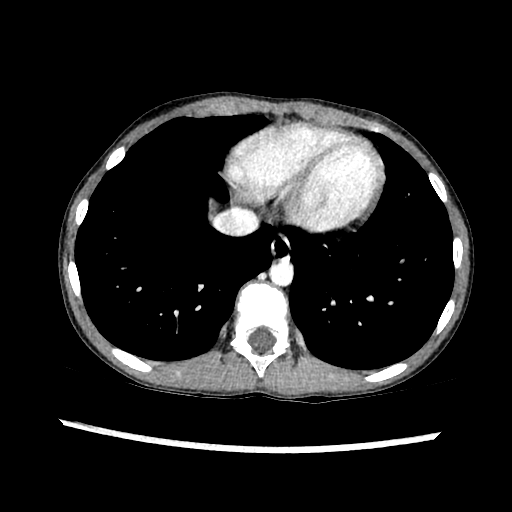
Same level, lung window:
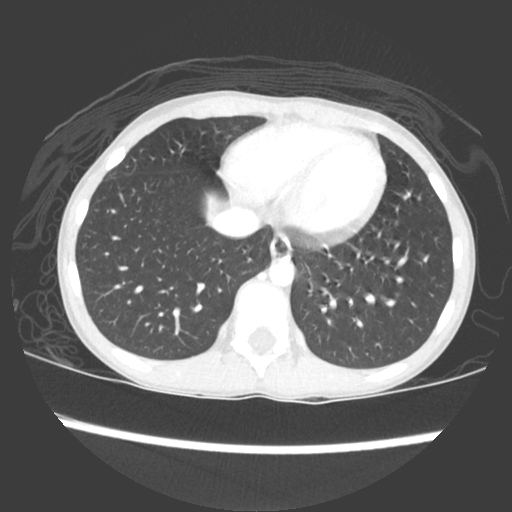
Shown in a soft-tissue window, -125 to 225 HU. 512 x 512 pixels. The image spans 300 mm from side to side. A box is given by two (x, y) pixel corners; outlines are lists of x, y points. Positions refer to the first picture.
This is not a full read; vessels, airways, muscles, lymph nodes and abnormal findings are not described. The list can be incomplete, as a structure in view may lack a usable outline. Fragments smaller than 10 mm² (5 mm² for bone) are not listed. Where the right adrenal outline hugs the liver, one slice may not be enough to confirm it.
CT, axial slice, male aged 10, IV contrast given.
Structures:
Right lung: outline (218, 116) (261, 116) (265, 121) (238, 137) (223, 152) (216, 174) (222, 181) (226, 197) (221, 199) (213, 193) (205, 196) (207, 225) (230, 238) (245, 238) (269, 225) (274, 231) (269, 243) (271, 262) (239, 286) (233, 308) (207, 350) (184, 359) (143, 357) (107, 339) (88, 314) (76, 265) (76, 237) (94, 191) (106, 173) (117, 166) (141, 138) (175, 118) with a hole (176, 308) (180, 311) (177, 333) (172, 313)
Liver: (209, 199)-(217, 219)
Heart: outline (298, 123) (353, 132) (368, 140) (378, 152) (384, 169) (383, 185) (372, 210) (356, 227) (336, 233) (309, 232) (259, 216) (239, 204) (230, 194) (224, 176) (224, 162) (229, 150) (240, 140) (264, 128)
Spinal canal: (249, 329)-(274, 350)
Esophagus: (270, 233)-(290, 260)
Left lung: outline (378, 134) (404, 150) (419, 165) (447, 213) (451, 227) (453, 285) (433, 330) (418, 349) (388, 365) (354, 369) (329, 363) (315, 355) (292, 316) (290, 288) (296, 268) (291, 259) (292, 246) (287, 229) (293, 228) (311, 236) (320, 247) (327, 249) (355, 234) (368, 221) (386, 183) (386, 166) (376, 139)
Bones: (67, 262)-(79, 295); (75, 199)-(87, 224); (106, 147)-(124, 168); outline (114, 349) (121, 350) (136, 357) (147, 364) (150, 367) (150, 369) (148, 371) (143, 372) (130, 367) (120, 361) (113, 354) (112, 350); outline (256, 283) (267, 284) (282, 294) (286, 304) (284, 319) (289, 344) (284, 352) (266, 366) (262, 376) (258, 375) (250, 361) (231, 344) (236, 334) (236, 325) (240, 316) (238, 304) (242, 291) (248, 285) with a hole (261, 324) (269, 326) (277, 338) (272, 355) (258, 356) (253, 354) (246, 341) (251, 329); outline (400, 363) (406, 365) (405, 369) (390, 378) (380, 381) (368, 381) (366, 379) (368, 376) (374, 373); (429, 173)-(446, 201); (437, 300)-(454, 332); (453, 238)-(462, 267)
Skin surface: outline (211, 92) (314, 98) (369, 110) (405, 130) (439, 168) (457, 197) (469, 226) (473, 274) (467, 304) (457, 328) (440, 352) (419, 372) (388, 389) (346, 399) (284, 400) (255, 394) (233, 397) (185, 395) (157, 391) (135, 383) (103, 361) (80, 337) (66, 310) (59, 271) (62, 223) (76, 188) (120, 135) (142, 115) (167, 102)